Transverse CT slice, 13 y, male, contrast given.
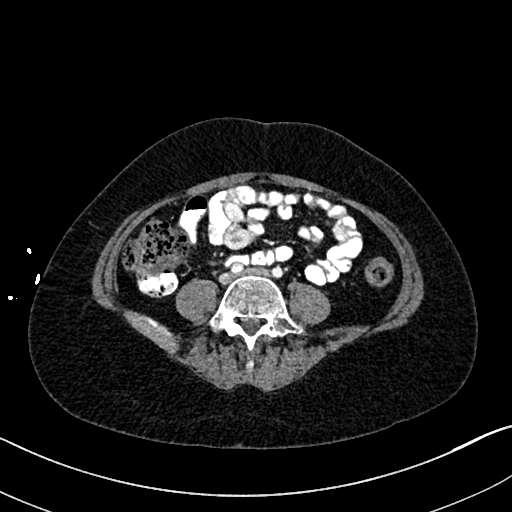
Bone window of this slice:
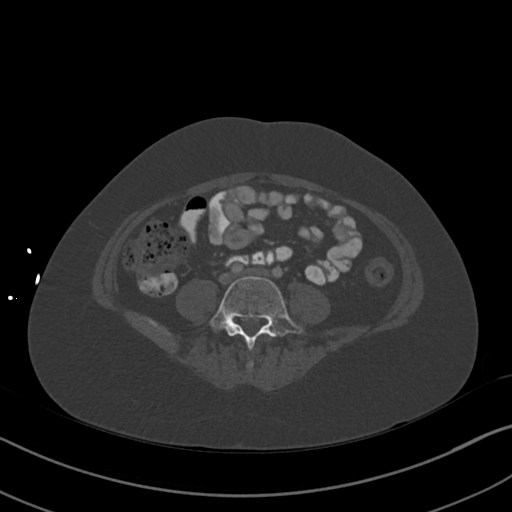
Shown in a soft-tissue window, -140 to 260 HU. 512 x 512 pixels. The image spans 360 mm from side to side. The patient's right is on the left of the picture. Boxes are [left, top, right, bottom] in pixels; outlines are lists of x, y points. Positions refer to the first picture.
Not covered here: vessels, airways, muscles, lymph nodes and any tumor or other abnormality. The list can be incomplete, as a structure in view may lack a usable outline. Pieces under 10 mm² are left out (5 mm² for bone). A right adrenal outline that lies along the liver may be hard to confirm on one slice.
Outlined structures:
| Label | Position |
|---|---|
| Small intestine | outline 243,185 261,192 309,193 344,205 361,234 361,248 351,260 351,267 341,271 335,281 323,285 306,278 305,268 317,259 323,260 326,252 338,243 333,232 337,220 324,209 307,206 301,199 291,205 292,215 288,219 279,217 278,208 272,206 271,213 263,221 264,232 242,249 209,241 209,213 206,211 197,226 196,241 192,243 187,231 177,224 187,199 194,194 209,199 216,192; outline 281,246 287,246 291,248 293,254 289,258 276,263 250,266 239,261 235,261 228,266 224,265 227,259 231,256 256,253; [297, 224, 323, 243]; 41.9 cm² |
| Large intestine | outline 151,219 168,220 183,229 190,245 188,259 175,267 177,288 171,294 159,298 142,294 136,278 124,269 121,261 121,252 126,241 129,238 135,238 143,225; [365, 257, 393, 286]; 22.7 cm² |
| Bones | outline 245,276 265,278 275,285 289,318 298,328 297,333 288,332 273,337 263,333 255,339 252,348 249,349 240,334 229,335 224,328 211,324 210,322 229,286 with a hole 237,315 247,319 264,317 267,323 254,335 249,336 233,321 |
| Skin surface | outline 215,118 303,122 327,128 385,162 426,202 463,263 477,317 473,364 461,387 443,405 375,435 335,445 222,449 198,444 152,443 118,435 81,421 49,395 32,363 28,323 38,281 56,247 80,213 137,156 177,130 |